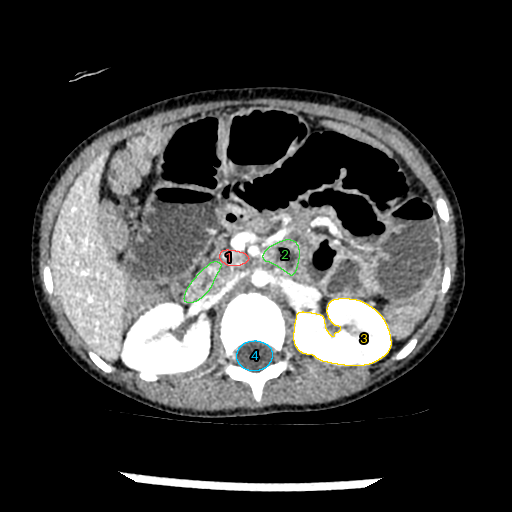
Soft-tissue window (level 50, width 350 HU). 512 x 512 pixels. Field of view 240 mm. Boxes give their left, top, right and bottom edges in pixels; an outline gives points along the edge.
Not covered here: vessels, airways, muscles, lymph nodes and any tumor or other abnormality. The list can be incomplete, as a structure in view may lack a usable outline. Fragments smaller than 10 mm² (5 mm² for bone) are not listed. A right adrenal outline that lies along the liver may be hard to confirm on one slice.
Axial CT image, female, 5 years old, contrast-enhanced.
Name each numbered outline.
1: pancreas
2: duodenum
3: left kidney
4: vertebral canal
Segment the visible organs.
Liver: outline (108, 148) (99, 179) (97, 213) (101, 236) (119, 265) (123, 281) (119, 352) (114, 360) (95, 352) (72, 325) (55, 286) (51, 261) (52, 239) (68, 191) (86, 167). Large bowel at left=99, top=200, right=131, bottom=253; outline (172, 124) (175, 124) (173, 130) (161, 146) (159, 152) (152, 159) (152, 168) (142, 176) (140, 184) (126, 193) (118, 194) (112, 192) (105, 183) (105, 174) (114, 153) (122, 148) (130, 138) (156, 127); outline (127, 283) (177, 283) (181, 289) (179, 293) (169, 301) (161, 302) (151, 306) (142, 312) (127, 326) (124, 326) (125, 285); outline (322, 120) (332, 120) (359, 130) (382, 143) (392, 151) (393, 155) (375, 145) (332, 127) (323, 125) (320, 123); outline (438, 267) (440, 267) (440, 277) (437, 289) (425, 317) (407, 336) (397, 339) (393, 336) (382, 313) (383, 306) (386, 304) (408, 302) (417, 297) (430, 284). The right kidney is at outline (165, 303) (175, 303) (181, 307) (181, 318) (167, 329) (178, 341) (181, 341) (187, 330) (198, 321) (204, 318) (210, 321) (209, 351) (206, 357) (197, 366) (176, 373) (150, 373) (129, 367) (123, 362) (121, 353) (130, 329) (146, 312). Small bowel at outline (255, 107) (290, 110) (301, 116) (311, 130) (340, 132) (385, 152) (399, 164) (410, 189) (431, 205) (439, 229) (437, 266) (427, 285) (417, 295) (397, 302) (380, 295) (326, 295) (317, 287) (297, 280) (301, 249) (298, 236) (289, 230) (290, 217) (283, 212) (275, 216) (270, 229) (263, 233) (250, 227) (220, 228) (194, 268) (182, 277) (165, 282) (128, 282) (124, 279) (123, 257) (138, 230) (146, 201) (156, 183) (158, 160) (169, 137) (177, 128) (200, 116) (224, 117). The duodenum is at outline (213, 261) (219, 262) (221, 266) (209, 290) (196, 301) (184, 301) (183, 298) (185, 291) (191, 281) (204, 267); left=262, top=239, right=299, bottom=275. Pancreas: left=219, top=249, right=249, bottom=265. The vertebral canal is at left=236, top=340, right=272, bottom=370. Left kidney: outline (338, 298) (360, 300) (382, 316) (391, 340) (390, 348) (384, 356) (369, 364) (344, 365) (322, 361) (297, 349) (293, 340) (296, 314) (303, 311) (322, 315) (326, 329) (333, 336) (340, 327) (330, 321) (326, 309) (331, 300). Bone at left=43, top=267, right=53, bottom=292; left=90, top=352, right=111, bottom=372; left=140, top=372, right=156, bottom=381; outline (249, 293) (265, 297) (279, 311) (285, 330) (281, 348) (277, 350) (263, 341) (253, 339) (243, 342) (232, 354) (227, 355) (220, 337) (224, 312) (234, 298) (240, 294); outline (278, 362) (285, 362) (285, 368) (276, 377) (268, 379) (264, 383) (262, 393) (258, 401) (254, 397) (252, 389) (247, 382) (231, 378) (225, 370) (229, 365) (232, 365) (243, 368) (249, 372) (258, 373) (268, 366) (276, 364); left=396, top=339, right=416, bottom=358; left=437, top=199, right=448, bottom=221; left=441, top=267, right=450, bottom=292. The body surface (skin) is at outline (255, 87) (310, 89) (352, 98) (392, 117) (426, 147) (449, 181) (461, 213) (464, 232) (461, 297) (445, 332) (420, 362) (393, 381) (350, 403) (320, 411) (255, 417) (192, 417) (154, 409) (87, 373) (68, 355) (48, 326) (36, 299) (31, 271) (32, 228) (38, 201) (65, 157) (82, 141) (114, 120) (183, 94).